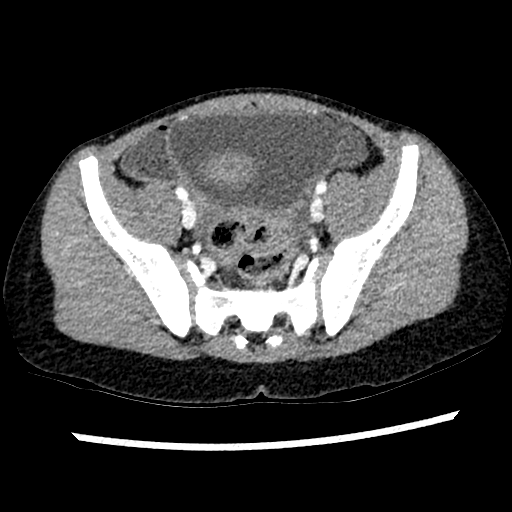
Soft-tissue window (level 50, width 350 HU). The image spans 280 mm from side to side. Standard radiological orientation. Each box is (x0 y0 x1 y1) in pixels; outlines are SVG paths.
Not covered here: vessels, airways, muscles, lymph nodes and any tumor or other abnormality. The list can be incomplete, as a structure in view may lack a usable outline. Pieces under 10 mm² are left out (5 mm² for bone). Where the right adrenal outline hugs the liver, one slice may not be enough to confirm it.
Transverse CT slice, female, 9 years old, IV contrast given.
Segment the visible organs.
- Small bowel: outline M165 122L170 123L166 133L167 152L179 173L201 199L217 208L226 210L208 223L200 240L194 233L198 215L190 201L191 194L187 187L181 183L168 184L135 179L124 174L120 166L122 156L134 142Z; (294 195 310 235); (344 148 368 166)
- Large bowel: outline M236 211L292 214L297 234L295 249L286 266L274 278L260 281L242 277L222 265L206 246L205 236L210 225L225 214Z
- Bladder: outline M248 108L298 109L335 116L359 128L366 142L339 166L320 177L291 209L257 212L222 207L202 197L186 180L170 155L168 133L180 118L187 115Z
- Bone: outline M90 156L97 161L103 195L118 223L135 239L164 248L185 282L191 317V324L185 334L174 333L163 322L126 262L96 227L86 203L79 166L81 160Z; outline M314 260L317 261L312 277L317 290L316 317L302 333L296 331L290 315L285 311L277 312L268 328L259 331L247 329L235 314L226 316L214 334L207 333L195 321L194 307L198 287L188 270L190 262L203 276V284L211 290L282 292L299 286Z; (235 336 246 347); (268 336 281 345); outline M410 145L417 147L415 196L411 209L372 265L349 317L335 333L330 334L326 330L319 293L322 277L335 248L343 240L363 234L379 221L394 193L402 149Z
- Body surface (skin): outline M239 87L287 88L325 96L413 128L436 144L480 196L510 248V292L495 335L479 347L402 381L311 399L254 398L224 404L167 403L117 393L32 365L16 343L1 297V279L28 211L59 164L80 144L170 104L208 92Z